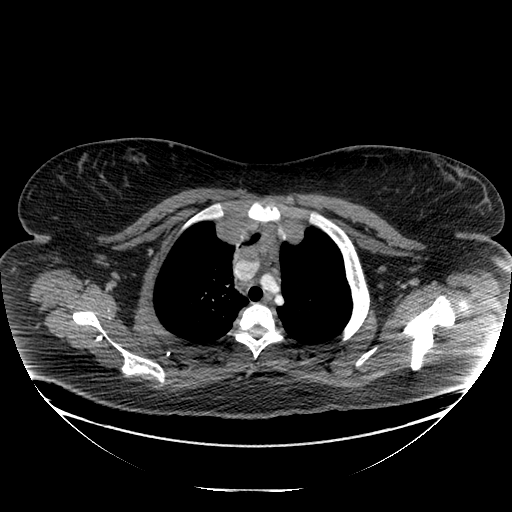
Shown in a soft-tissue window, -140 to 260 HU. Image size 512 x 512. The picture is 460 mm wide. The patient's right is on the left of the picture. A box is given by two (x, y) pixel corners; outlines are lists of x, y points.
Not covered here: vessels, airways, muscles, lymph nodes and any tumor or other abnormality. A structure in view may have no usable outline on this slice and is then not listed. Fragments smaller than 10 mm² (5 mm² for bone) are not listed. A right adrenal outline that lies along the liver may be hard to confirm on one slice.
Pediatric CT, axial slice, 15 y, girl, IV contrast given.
On this slice:
Vertebral canal at (249, 325)-(265, 339). Right lung at outline (201, 222) (211, 222) (216, 237) (232, 248) (231, 285) (247, 298) (247, 303) (238, 310) (231, 327) (223, 335) (212, 341) (198, 342) (181, 337) (163, 325) (155, 309) (154, 297) (157, 278) (173, 246) (189, 228). The left lung is at outline (309, 228) (325, 234) (339, 250) (352, 301) (350, 315) (341, 331) (315, 343) (303, 343) (291, 336) (277, 310) (285, 304) (281, 246) (283, 243) (297, 246). Right breast at outline (129, 137) (180, 143) (237, 162) (246, 171) (230, 181) (169, 195) (132, 220) (108, 230) (41, 236) (24, 228) (17, 213) (18, 202) (26, 183) (43, 163) (79, 144). Left breast at outline (365, 144) (435, 152) (471, 166) (493, 185) (500, 196) (504, 209) (501, 230) (489, 238) (453, 237) (418, 231) (319, 187) (297, 171) (297, 163) (308, 156). Bone: outline (82, 311) (92, 312) (96, 316) (100, 326) (106, 335) (114, 343) (135, 356) (144, 358) (157, 364) (164, 373) (163, 381) (151, 379) (148, 373) (125, 373) (122, 370) (125, 363) (125, 358) (122, 352) (113, 345) (100, 330) (93, 325) (83, 325) (75, 322) (72, 315) (76, 312); outline (215, 205) (219, 205) (222, 211) (222, 214) (219, 217) (213, 219) (202, 219) (198, 221) (193, 221) (185, 226) (190, 219); outline (255, 304) (264, 306) (271, 312) (272, 319) (274, 321) (274, 329) (282, 337) (280, 340) (273, 341) (266, 345) (256, 357) (254, 356) (252, 350) (246, 344) (238, 341) (235, 337) (235, 335) (238, 333) (246, 332) (255, 340) (258, 340) (268, 330) (259, 323) (255, 323) (249, 329) (245, 330) (241, 328) (239, 322) (242, 318) (244, 311); (248, 203)-(279, 221); outline (311, 214) (321, 216) (337, 226) (346, 235) (358, 258) (368, 291) (369, 304) (366, 316) (358, 329) (347, 339) (344, 338) (345, 329) (352, 317) (354, 302) (351, 285) (347, 278) (343, 252) (333, 238) (311, 220); outline (375, 348) (375, 350) (361, 364) (356, 364) (364, 354); outline (439, 296) (443, 296) (449, 301) (451, 305) (450, 307) (453, 309) (455, 316) (453, 323) (455, 326) (447, 327) (437, 324) (432, 329) (433, 344) (430, 348) (431, 351) (429, 350) (424, 354) (420, 367) (413, 369) (410, 364) (414, 338) (411, 335) (404, 333) (404, 329) (411, 319) (430, 307); (458, 300)-(469, 313). Body surface (skin) at outline (116, 138) (160, 138) (231, 160) (262, 164) (297, 160) (347, 146) (379, 144) (434, 152) (474, 168) (492, 183) (502, 200) (504, 222) (498, 240) (511, 253) (510, 293) (488, 363) (473, 385) (463, 395) (449, 401) (444, 414) (431, 423) (425, 422) (425, 418) (440, 405) (438, 401) (422, 400) (382, 409) (325, 411) (269, 419) (217, 419) (119, 411) (35, 381) (15, 342) (1, 286) (0, 256) (26, 235) (16, 215) (20, 195) (34, 172) (53, 156) (98, 139).